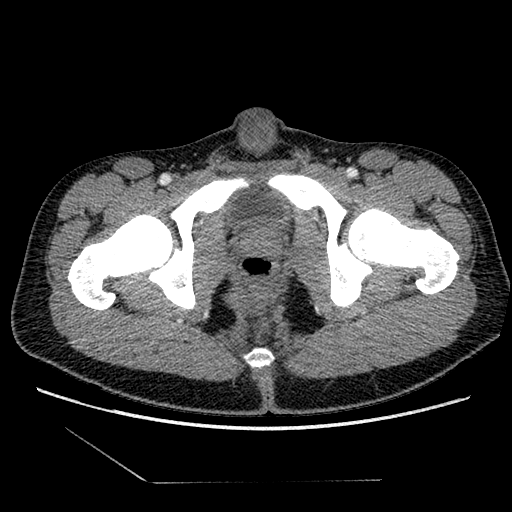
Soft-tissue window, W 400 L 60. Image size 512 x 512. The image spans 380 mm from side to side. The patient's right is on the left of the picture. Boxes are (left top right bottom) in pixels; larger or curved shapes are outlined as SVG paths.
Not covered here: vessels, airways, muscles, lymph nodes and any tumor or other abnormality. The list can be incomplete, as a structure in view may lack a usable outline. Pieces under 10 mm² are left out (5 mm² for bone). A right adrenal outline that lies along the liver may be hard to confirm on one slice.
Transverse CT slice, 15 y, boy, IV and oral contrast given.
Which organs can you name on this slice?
Right proximal femur, urinary bladder, rectum, prostate and left proximal femur.
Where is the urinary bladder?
At (227 186 289 227).
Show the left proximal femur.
Outline M369 209L385 212L409 228L432 230L450 243L459 256L451 282L440 291L426 293L416 285L417 280L426 276L423 266L390 265L358 258L350 245L349 229L354 220Z.
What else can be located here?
- Right proximal femur: outline M140 215L153 217L166 227L172 244L169 257L152 269L104 278L100 288L103 292L114 294L112 303L103 309L85 305L77 298L68 279L72 264L86 247L107 240L122 225Z
- Rectum: (235 255 280 320)
- Prostate: (235 229 281 254)
- Other bones: outline M240 179L243 182L216 210L209 213L198 211L193 218L191 238L194 249L191 281L195 303L192 307L184 309L174 304L163 290L149 279L150 272L164 264L174 249L182 246V239L172 213L203 186L216 180Z; (246 348 272 366); outline M278 175L305 176L317 181L344 209L345 214L336 241L350 254L361 260L370 272L361 282L359 296L349 305L339 306L330 297V272L326 250L329 232L323 208L319 205L308 209L296 206L282 191L269 183L271 178Z
- Outer skin contour: outline M253 107L265 108L289 126L330 140L388 142L423 148L443 156L461 170L485 205L510 278V293L495 339L440 378L388 401L330 415L293 418L268 415L255 419L189 415L136 403L79 381L24 351L12 331V303L34 220L58 181L75 168L105 156L137 150L158 151L188 144L224 128L239 113Z